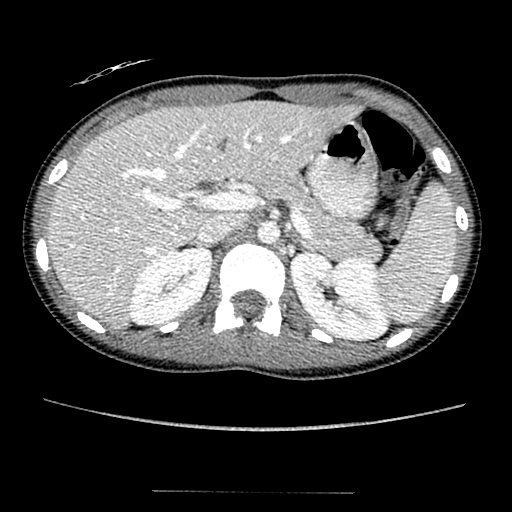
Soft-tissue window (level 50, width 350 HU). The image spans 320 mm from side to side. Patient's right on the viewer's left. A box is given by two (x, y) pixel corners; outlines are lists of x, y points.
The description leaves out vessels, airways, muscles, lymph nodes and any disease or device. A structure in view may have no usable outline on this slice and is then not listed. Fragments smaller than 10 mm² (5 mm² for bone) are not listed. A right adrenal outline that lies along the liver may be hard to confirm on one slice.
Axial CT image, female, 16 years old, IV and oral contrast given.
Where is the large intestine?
Outline (366, 108) (379, 110) (402, 123) (423, 148) (427, 160) (425, 173) (415, 189) (407, 224) (398, 243) (393, 247) (386, 246) (384, 242) (392, 226) (396, 206) (384, 193) (380, 180) (380, 165) (361, 124) (360, 117).
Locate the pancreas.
Outline (298, 175) (303, 178) (305, 187) (313, 200) (326, 214) (343, 222) (360, 225) (381, 244) (382, 256) (379, 261) (342, 261) (323, 255) (310, 242) (312, 231) (304, 216) (283, 199) (269, 199) (262, 193) (262, 190) (279, 186).
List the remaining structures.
Liver: outline (254, 100) (300, 106) (352, 104) (363, 108) (331, 132) (289, 177) (269, 184) (221, 180) (192, 187) (185, 201) (191, 208) (208, 214) (190, 241) (158, 254) (138, 271) (129, 291) (129, 324) (126, 327) (108, 325) (79, 306) (53, 268) (47, 230) (58, 188) (84, 149) (106, 130) (145, 112)
Right kidney: outline (191, 247) (204, 247) (211, 252) (211, 270) (201, 297) (191, 307) (167, 321) (153, 325) (134, 323) (130, 319) (128, 308) (132, 288) (140, 271) (152, 260) (167, 252)
Spinal canal: (233, 290)-(265, 315)
Left kidney: outline (303, 252) (317, 253) (332, 266) (342, 262) (367, 262) (376, 267) (375, 290) (389, 320) (383, 334) (369, 340) (347, 339) (325, 330) (310, 316) (298, 298) (290, 271) (293, 258)
Left adrenal gland: (299, 240)-(312, 250)
Stomach: outline (350, 121) (357, 123) (362, 129) (377, 173) (375, 204) (370, 213) (361, 219) (342, 219) (329, 213) (317, 201) (306, 179) (306, 169) (318, 148)
Small intestine: (374, 212)-(390, 232)
Spleen: outline (433, 181) (443, 185) (451, 200) (455, 222) (454, 257) (447, 277) (428, 309) (413, 321) (398, 322) (391, 318) (381, 300) (378, 277) (406, 231) (420, 195)
Skeleton: (36, 239)-(48, 270); outline (62, 160) (65, 160) (67, 164) (65, 172) (59, 179) (52, 183) (49, 183) (49, 177) (52, 170); outline (78, 312) (82, 312) (95, 320) (104, 329) (104, 331) (98, 332) (82, 323) (78, 318); (160, 321)-(178, 332); outline (246, 243) (271, 251) (283, 266) (284, 284) (277, 302) (281, 316) (277, 335) (262, 331) (255, 325) (262, 320) (266, 307) (269, 307) (272, 302) (268, 302) (261, 292) (253, 288) (237, 291) (229, 298) (234, 309) (233, 315) (241, 318) (242, 324) (217, 333) (213, 330) (216, 310) (222, 299) (219, 286) (223, 259) (236, 246); (311, 329)-(332, 342); outline (405, 329) (410, 329) (412, 331) (409, 337) (397, 345) (391, 347) (388, 347) (386, 345) (387, 341) (392, 336); (432, 148)-(450, 172); outline (453, 274) (456, 275) (458, 278) (457, 286) (449, 299) (443, 302) (441, 299) (444, 286) (449, 277); (455, 206)-(468, 230)
Outer skin contour: outline (338, 73) (379, 78) (411, 95) (449, 140) (473, 184) (481, 217) (477, 268) (459, 311) (429, 345) (389, 367) (327, 382) (290, 381) (249, 371) (175, 374) (135, 367) (102, 355) (75, 338) (55, 319) (28, 275) (22, 249) (22, 223) (28, 194) (40, 166) (78, 121) (130, 88) (166, 78) (195, 74) (293, 76)